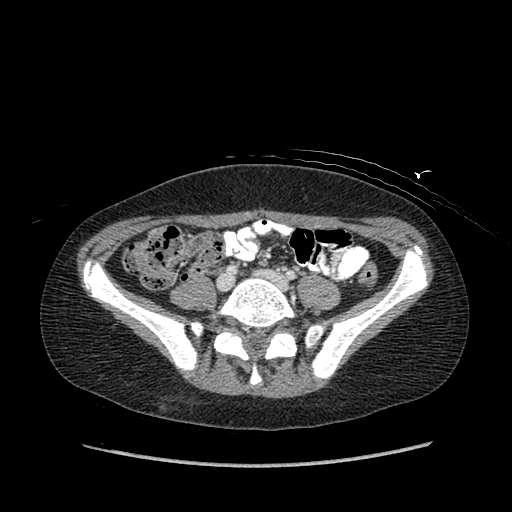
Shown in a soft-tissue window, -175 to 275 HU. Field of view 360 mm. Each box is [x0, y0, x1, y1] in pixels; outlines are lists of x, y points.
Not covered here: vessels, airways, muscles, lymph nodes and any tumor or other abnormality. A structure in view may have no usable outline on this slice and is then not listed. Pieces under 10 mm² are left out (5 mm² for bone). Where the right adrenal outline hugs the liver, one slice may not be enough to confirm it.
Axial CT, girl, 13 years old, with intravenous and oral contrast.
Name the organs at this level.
Small bowel and large bowel.
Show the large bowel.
Outline 167,224 177,226 186,236 203,231 217,232 223,246 223,260 209,266 201,275 177,281 165,289 150,290 124,270 123,247 128,242 142,240 149,230; [359, 261, 378, 288].
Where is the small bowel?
Outline 258,219 300,228 343,228 350,232 355,244 367,250 368,258 351,276 335,280 298,264 290,245 278,234 266,237 251,261 226,257 222,233 235,232.
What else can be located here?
Bone: outline 87,262 90,263 90,270 97,263 112,285 132,303 182,323 183,332 196,354 194,366 191,369 177,366 166,346 146,325 119,308 93,297 91,289 87,288 84,282 83,270; [191, 323, 201, 335]; [214, 332, 248, 360]; [221, 278, 293, 326]; [250, 368, 261, 384]; [265, 333, 296, 359]; [306, 326, 322, 346]; outline 414,246 417,246 422,252 420,257 426,273 427,284 394,304 364,328 347,347 333,372 327,377 318,377 314,373 312,363 332,331 333,325 355,317 379,303 397,281 406,253 408,251 417,252
Body surface (skin): outline 253,162 308,165 345,172 409,198 433,220 455,258 469,306 469,326 463,351 451,374 438,388 416,401 350,421 303,429 263,431 205,427 136,413 76,387 58,372 42,340 40,303 52,264 72,232 96,212 172,178 224,164